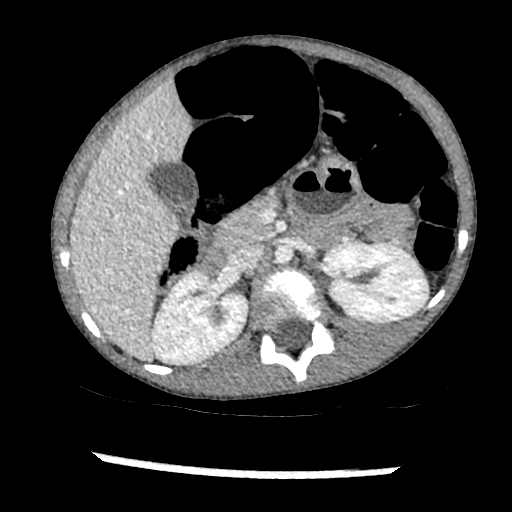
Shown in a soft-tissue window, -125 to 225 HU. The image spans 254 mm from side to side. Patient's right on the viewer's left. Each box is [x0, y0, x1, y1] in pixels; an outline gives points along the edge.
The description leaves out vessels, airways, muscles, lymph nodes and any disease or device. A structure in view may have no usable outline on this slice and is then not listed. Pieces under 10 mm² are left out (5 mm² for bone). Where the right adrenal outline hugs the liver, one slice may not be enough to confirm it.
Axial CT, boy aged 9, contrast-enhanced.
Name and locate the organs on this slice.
- Spinal canal: [275, 318, 310, 349]
- Liver: outline 167,78 171,78 177,100 189,117 191,127 177,160 156,161 143,173 149,192 176,214 175,229 155,279 148,334 148,347 153,359 146,362 109,339 87,311 78,292 69,240 80,192 105,140 125,113
- Gallbladder: [145, 163, 195, 211]
- Stomach: outline 326,156 338,156 353,166 359,179 359,195 347,206 327,216 307,216 295,212 287,202 287,191 292,178 300,170 316,165
- Pancreas: outline 265,196 275,196 280,202 280,207 266,208 259,214 260,221 264,225 269,224 274,228 275,235 270,239 249,243 232,251 222,251 216,248 213,244 212,237 219,226 238,211
- Duodenum: outline 210,243 216,250 220,252 226,252 229,255 217,272 213,275 210,275 201,270 198,266 200,259
- Small intestine: outline 362,191 376,202 408,205 412,209 415,226 410,251 391,241 345,238 320,252 300,235 285,234 290,226 289,211 310,218 332,216 354,203
- Large intestine: outline 244,44 285,46 360,68 397,88 424,117 447,155 459,204 455,250 445,279 433,295 426,272 412,252 416,230 413,208 406,203 383,203 370,197 362,187 357,167 333,152 296,167 225,217 210,234 194,265 180,274 164,295 156,295 158,274 176,234 178,215 188,211 197,198 196,174 181,161 182,148 192,131 193,120 178,97 173,75 178,69 211,54
- Right kidney: outline 191,270 206,274 210,278 212,291 218,297 242,294 248,302 247,319 240,333 209,359 195,365 169,365 152,351 152,325 167,294 178,279
- Left kidney: outline 350,239 366,244 388,242 409,252 427,280 427,302 410,317 388,323 367,323 347,315 327,292 333,278 322,270 321,260 331,247
- Skeleton: [60, 252, 69, 265]; [82, 313, 99, 336]; [145, 364, 170, 374]; outline 316,322 321,324 329,335 333,343 333,348 330,352 316,354 311,359 305,369 304,379 300,381 297,380 294,374 282,364 265,363 262,360 260,352 262,340 265,336 268,336 273,342 275,350 278,353 285,354 296,362 302,353 312,345 312,331; outline 285,270 297,272 304,276 311,283 313,292 307,298 307,301 319,312 319,314 315,318 308,319 297,309 295,303 286,293 282,291 272,291 266,289 266,286 270,285 269,280 278,272 283,272; [429, 290, 443, 306]; [458, 230, 467, 249]
- Outer skin contour: outline 287,37 322,40 375,58 410,76 437,100 457,132 473,177 476,216 469,263 456,294 429,330 397,358 368,375 331,387 239,401 172,395 110,363 70,317 60,296 52,264 50,231 56,194 72,158 93,126 144,78 206,48